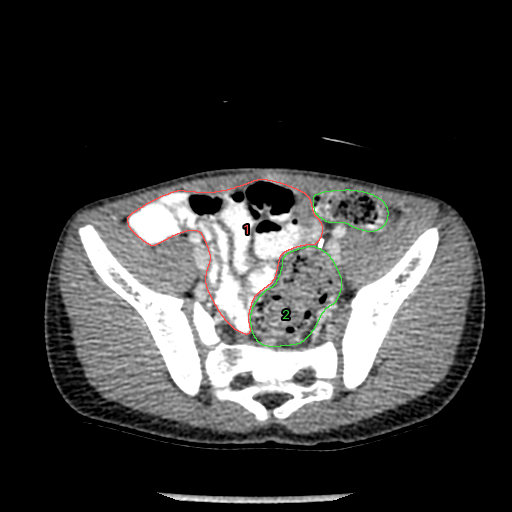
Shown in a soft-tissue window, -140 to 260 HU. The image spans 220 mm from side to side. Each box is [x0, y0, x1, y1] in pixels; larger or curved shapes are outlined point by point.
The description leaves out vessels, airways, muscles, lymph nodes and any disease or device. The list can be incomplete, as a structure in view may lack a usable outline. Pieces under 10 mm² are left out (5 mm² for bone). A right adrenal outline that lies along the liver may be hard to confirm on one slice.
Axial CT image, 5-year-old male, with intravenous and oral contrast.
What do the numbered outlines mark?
1: small intestine
2: large intestine
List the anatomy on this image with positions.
Small intestine: outline 257,179 280,182 304,192 321,222 322,233 315,244 294,247 280,256 274,279 251,303 248,314 250,331 245,334 224,319 207,290 205,275 210,255 200,232 187,230 150,245 130,229 127,217 146,203 173,191 214,192. The large intestine is at outline 307,246 320,248 333,260 341,277 339,295 300,343 263,345 251,330 252,306 276,282 285,254; outline 345,189 367,192 381,199 388,211 385,224 377,230 366,231 344,222 325,221 315,213 313,207 313,196 315,194. Bones: outline 87,225 98,233 118,263 134,275 139,283 156,293 179,299 179,309 188,321 198,351 201,379 194,394 186,393 174,381 142,316 97,273 79,232 80,228; outline 196,304 203,310 205,310 205,313 213,323 214,331 219,338 219,340 214,344 207,345 200,338 193,321 195,317; outline 328,341 333,344 337,356 334,377 318,377 315,368 308,365 281,383 293,383 306,388 320,380 332,386 332,394 327,399 304,403 283,418 275,416 274,410 292,399 294,396 291,393 261,390 254,394 252,399 261,404 267,414 264,420 259,420 253,412 236,401 220,399 216,390 226,387 215,387 206,371 208,353 220,343 229,346 245,344 275,352 302,352 320,347 with a hole 250,369 255,380 265,383 265,386 233,392 226,386 236,373; outline 432,228 436,229 438,240 426,272 394,314 365,378 354,387 347,387 343,377 342,340 352,312 352,300 362,287 389,272 414,242 427,229. The skin surface is at outline 284,168 328,172 428,194 450,205 465,221 481,259 485,320 474,363 452,399 433,416 378,437 308,446 185,442 98,421 73,409 54,382 44,339 44,302 50,263 68,220 94,201 191,174 218,169.